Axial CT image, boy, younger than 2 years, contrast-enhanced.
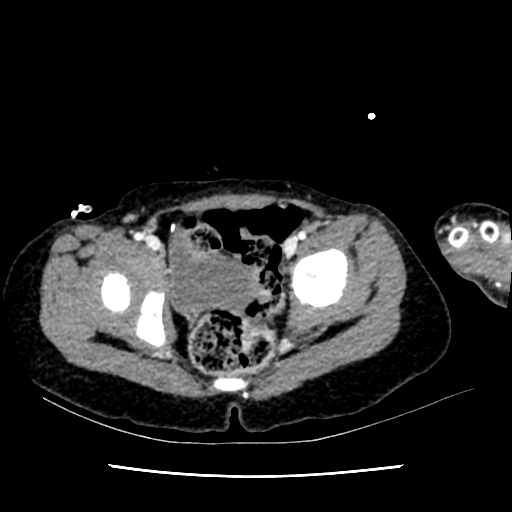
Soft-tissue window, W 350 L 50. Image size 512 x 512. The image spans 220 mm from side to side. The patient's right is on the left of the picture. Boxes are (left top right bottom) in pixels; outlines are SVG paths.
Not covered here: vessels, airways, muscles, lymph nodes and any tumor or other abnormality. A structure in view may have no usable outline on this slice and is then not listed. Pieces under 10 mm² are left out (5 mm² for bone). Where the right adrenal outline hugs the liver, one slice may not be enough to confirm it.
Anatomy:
Small intestine: (176 212 200 229). Large intestine: outline M274 203L296 205L303 210L304 218L287 239L281 254L284 309L278 318L263 325L242 312L254 297L267 298L270 295L259 280V268L243 263L233 252L204 249L195 244L190 235L206 209H256Z. Urinary bladder at outline M177 228L188 230L191 242L202 250L234 254L242 264L257 267V279L268 295L253 296L240 311L219 305L194 317L178 312L170 296L169 260V240Z. Rectum at outline M217 308L234 310L270 334L274 343V354L264 368L245 376H214L204 374L193 366L187 349L190 332L203 315Z. Right femoral head: outline M113 273H120L124 277L129 287L128 302L123 309L118 311L108 308L102 299V286L104 278L107 275Z. Other bones: outline M150 292L163 294L161 322L165 338L163 343L159 346H156L146 341L138 336L136 333L137 323L142 314V303Z; (215 378 244 390); outline M330 249L339 250L346 258L347 270L345 285L341 291L342 294L337 301L324 306L316 307L307 302L303 303L295 294L292 285L294 268L303 258Z; (449 227 467 247); (480 222 498 241). Skin surface at outline M205 174L293 182L370 206L384 214L423 259L441 289L449 314V339L443 354L426 371L362 411L261 433L235 427L203 435L150 429L95 415L41 387L22 358L1 304V299L4 300L1 281L18 253L37 234L63 218L72 215L93 218L114 208L129 193L148 184Z; outline M462 204H485L510 216L509 297L496 299L488 296L453 272L442 260L436 245V226L447 211Z.